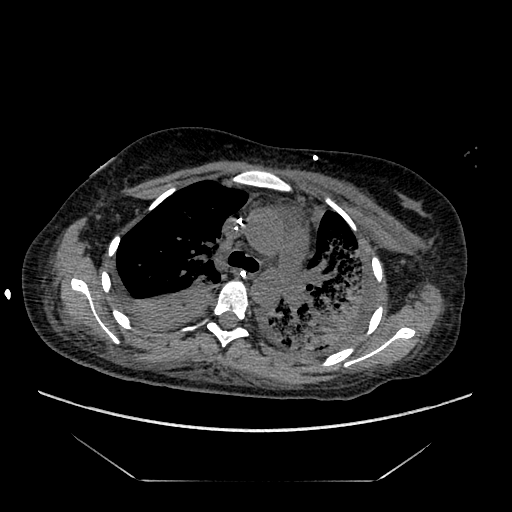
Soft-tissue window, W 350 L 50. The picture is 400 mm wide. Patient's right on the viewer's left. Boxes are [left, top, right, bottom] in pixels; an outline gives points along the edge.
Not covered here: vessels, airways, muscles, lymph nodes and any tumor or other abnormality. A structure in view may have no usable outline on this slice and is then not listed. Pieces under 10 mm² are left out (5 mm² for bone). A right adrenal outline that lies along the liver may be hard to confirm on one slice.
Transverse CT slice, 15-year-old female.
Outlined structures:
- Vertebral canal: outline 228,311 234,313 238,320 236,325 230,329 222,327 218,321 218,317 222,313
- Right lung: outline 203,180 247,194 242,206 225,219 215,241 207,244 211,248 209,257 205,254 200,257 213,262 219,280 214,282 200,274 187,287 176,291 134,297 116,267 116,252 121,239 169,196
- Left lung: outline 326,210 332,210 342,217 357,238 357,248 353,258 353,268 346,282 339,286 332,295 324,296 316,301 306,289 312,276 306,267 306,260 313,231
- Esophagus: outline 230,267 248,271 254,274 254,276 249,282 235,280 231,278 228,274
- Right breast: outline 181,127 206,128 245,139 251,146 251,155 248,160 220,158 192,163 129,186 121,186 113,181 109,167 120,151 156,132
- Left breast: outline 349,153 396,163 431,185 447,200 457,216 460,228 456,237 444,244 428,241 368,194 339,177 338,161
- Bone: outline 73,279 78,279 85,283 93,306 95,308 95,312 99,316 101,322 117,339 117,342 114,341 100,325 97,318 93,314 93,310 91,308 87,296 83,292 76,290 72,287 71,282; [102, 273, 109, 290]; [108, 237, 119, 254]; outline 115,311 120,312 127,318 129,323 128,327 123,327 117,321 114,316; outline 168,190 172,191 154,207 151,207 152,204 163,193; [182, 323, 203, 331]; outline 211,323 215,324 222,331 225,332 241,328 245,330 247,334 231,339 223,345 218,337 208,328 208,325; outline 231,282 239,282 243,285 245,289 245,297 247,304 243,316 241,318 237,316 231,305 219,314 215,311 223,288; outline 246,172 264,172 270,174 286,184 288,188 277,189 264,186 256,186 249,183 237,181 235,179 236,177; outline 346,349 350,349 351,352 344,359 331,365 325,365 326,360 331,355; outline 329,200 340,208 349,217 354,227 328,202; outline 401,328 411,329 413,331 413,335 407,338 400,337 391,340 378,351 366,357 363,356 361,359 359,358 356,362 346,365 346,363 350,360 356,358 372,348 375,348 391,337 393,337; outline 379,308 381,309 381,317 379,322 375,329 369,332 368,329 370,320 375,311; [372, 258, 381, 279]
- Body surface (skin): outline 179,127 211,128 281,148 374,156 408,168 435,187 459,218 467,255 459,334 444,361 428,373 389,381 352,399 250,399 126,381 72,361 46,344 30,321 22,295 22,268 31,243 68,197 99,167 136,140 160,130